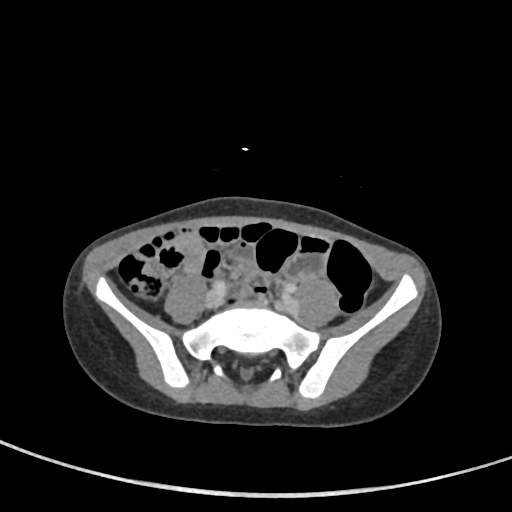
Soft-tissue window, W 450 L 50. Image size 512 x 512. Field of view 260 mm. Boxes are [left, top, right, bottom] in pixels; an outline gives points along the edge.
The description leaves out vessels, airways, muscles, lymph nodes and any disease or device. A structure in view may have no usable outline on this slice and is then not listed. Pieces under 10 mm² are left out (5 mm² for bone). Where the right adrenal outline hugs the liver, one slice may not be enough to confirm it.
Axial CT image, girl, 4 years old, contrast given.
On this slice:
The small intestine is at outline 255,222 269,222 272,225 252,246 255,267 270,277 269,288 262,303 227,304 226,284 221,279 210,282 196,274 187,273 172,281 158,259 158,253 181,235 183,226 235,226 with a hole 222,249 226,250 230,258 246,264 245,274 234,282 229,282 220,271; [282, 235, 330, 281]. The large intestine is at outline 170,229 179,229 179,235 161,247 156,254 158,263 169,278 169,283 159,299 147,300 137,297 127,289 119,278 115,267 116,262 122,256 156,235; [254, 228, 300, 273]; outline 338,238 348,240 357,246 366,256 373,270 373,282 365,296 363,305 353,314 344,314 338,310 339,294 325,274 326,261 331,245. Bones at outline 100,278 105,280 112,293 127,310 145,324 165,333 169,337 175,355 188,380 184,386 174,387 165,380 160,361 146,337 121,313 97,296 96,287; outline 236,308 266,309 285,316 304,330 316,333 319,336 317,347 295,368 290,366 286,353 278,347 261,352 243,352 225,345 216,345 211,349 208,359 200,359 188,350 183,340 186,332 218,314; [214, 366, 221, 375]; [271, 369, 280, 380]; outline 404,275 411,278 417,292 415,297 369,329 346,350 338,360 322,392 318,396 305,397 299,390 300,385 318,360 326,342 331,338 350,334 372,319 387,303. Skin surface: outline 227,196 312,206 394,240 422,259 439,298 441,333 426,376 401,407 377,421 344,428 202,423 133,409 107,394 85,373 69,345 62,315 66,280 82,251 98,238 129,224 194,202.